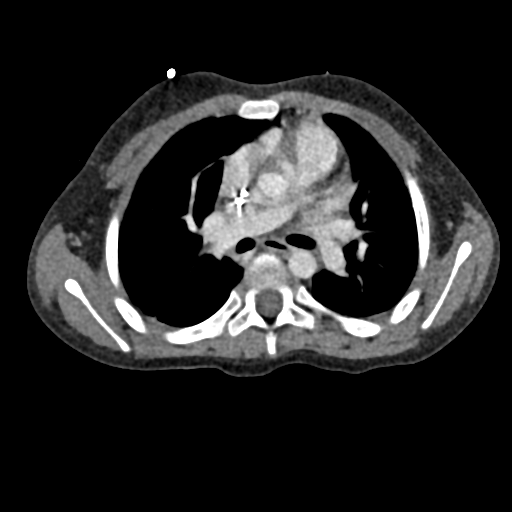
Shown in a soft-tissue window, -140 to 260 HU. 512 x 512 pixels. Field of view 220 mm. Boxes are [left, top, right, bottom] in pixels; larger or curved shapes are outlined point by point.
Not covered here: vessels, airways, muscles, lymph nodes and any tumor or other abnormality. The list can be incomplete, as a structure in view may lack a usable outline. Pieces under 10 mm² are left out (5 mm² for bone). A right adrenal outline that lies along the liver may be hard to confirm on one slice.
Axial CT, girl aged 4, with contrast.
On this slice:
- Right lung: outline 226,116 256,120 261,126 250,139 221,158 221,180 212,210 198,225 189,214 185,220 188,229 200,238 201,255 209,255 218,262 229,259 241,268 242,274 224,302 208,317 191,325 172,325 146,313 130,298 119,268 120,229 140,176 164,145 191,124; [236, 238, 253, 251]
- Heart: outline 299,120 328,128 343,149 351,178 347,207 352,220 349,240 329,241 304,232 211,236 206,224 216,210 228,158 270,130 285,130
- Spinal canal: outline 264,290 274,290 278,292 282,298 281,309 275,315 267,316 257,311 256,298
- Esophagus: [261, 237, 291, 258]
- Left lung: outline 330,116 344,118 360,128 388,158 401,179 415,223 417,254 407,286 388,307 362,315 335,309 314,295 314,278 323,272 343,279 349,288 355,280 362,294 365,282 360,267 372,245 366,237 370,234 389,236 392,233 381,227 365,226 370,219 368,210 373,191 369,186 365,186 358,214 354,213 353,200 362,178 354,175 352,156 328,122; [346, 246, 354, 254]
- Bones: outline 68,279 76,281 88,303 98,316 118,337 125,342 128,347 126,351 121,348 113,336 96,319 87,306 77,296 66,289 65,282; outline 114,218 116,218 117,220 117,284 114,284 110,277 106,261 106,239 108,229; [115, 298, 145, 332]; outline 233,291 237,294 240,303 239,306 225,321 220,333 212,337 205,337 188,343 174,343 168,340 166,337 168,333 173,333 184,328 195,326 215,314 226,303; outline 253,289 256,291 253,295 255,311 263,320 265,327 252,324 237,334 232,335 228,329 228,323 233,320 245,307 246,295 249,291; outline 266,100 272,100 277,104 277,110 272,117 248,117 240,113 240,109 245,102; [254, 254, 277, 265]; [266, 333, 275, 353]; outline 282,286 287,287 291,291 292,302 313,317 312,327 294,325 288,322 276,325 277,317 283,307 283,294 279,289; [296, 286, 326, 311]; outline 337,316 343,318 354,318 370,322 379,326 380,329 373,335 363,337 354,335 344,327 342,322 337,318; [391, 290, 419, 323]; outline 409,179 412,179 415,182 421,194 428,220 429,245 427,257 422,267 420,264 418,226 413,201 410,193 410,188 408,184; outline 464,242 468,242 470,244 471,250 467,257 458,266 449,288 431,323 424,328 422,327 422,324 432,312 440,299 451,276 458,250
- Skin surface: outline 180,72 211,72 252,83 269,83 312,74 339,74 366,82 398,102 469,181 497,232 499,265 495,280 485,302 469,324 444,347 413,363 355,373 297,364 249,376 212,369 140,371 116,367 77,351 53,333 36,312 28,293 26,272 36,233 58,195 112,123 153,85